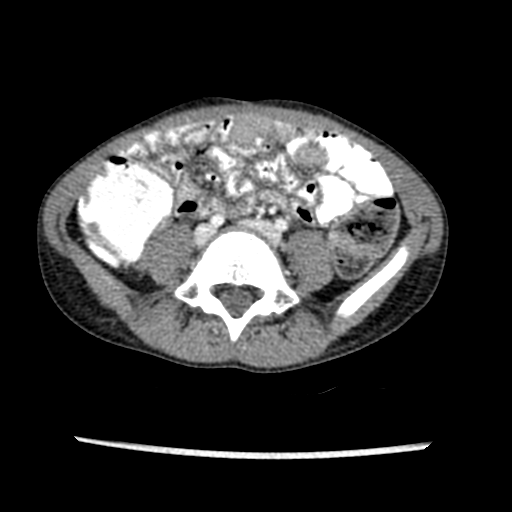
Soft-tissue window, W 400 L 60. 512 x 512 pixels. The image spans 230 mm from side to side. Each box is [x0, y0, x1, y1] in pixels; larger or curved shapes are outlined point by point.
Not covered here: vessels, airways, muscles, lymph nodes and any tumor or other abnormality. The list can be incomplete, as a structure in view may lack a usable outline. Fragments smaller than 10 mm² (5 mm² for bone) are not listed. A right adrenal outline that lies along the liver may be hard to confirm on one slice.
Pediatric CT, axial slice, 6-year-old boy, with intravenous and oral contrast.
Outlined structures:
| Organ or tissue | Where |
|---|---|
| Small intestine | outline 229,112 258,114 342,134 374,155 393,189 358,202 322,227 306,225 284,207 266,201 259,202 251,215 239,218 228,218 220,213 201,219 175,215 176,191 172,183 158,169 128,154 125,149 150,131 |
| Large intestine | outline 114,153 149,166 173,190 169,215 139,262 129,269 111,267 91,251 82,234 77,213 78,199 87,181; outline 384,195 393,196 399,208 399,220 393,240 387,251 365,274 354,280 346,280 337,274 328,256 327,237 330,227 344,214 372,198 |
| Bones | outline 232,231 251,234 267,246 286,284 298,298 296,303 280,313 272,311 267,315 254,315 235,340 230,338 228,328 219,315 207,313 198,305 192,306 175,294 213,241 with a hole 222,282 251,284 261,288 264,295 240,318 235,319 209,291 213,284; outline 402,247 405,247 407,255 401,267 353,313 345,317 339,314 338,310 345,299 380,271 |
| Skin surface | outline 201,97 287,99 312,104 374,134 414,165 439,196 447,218 445,262 438,284 426,304 395,331 364,348 323,363 277,373 181,365 107,342 70,320 50,296 40,270 37,222 46,192 70,165 105,140 162,110 |